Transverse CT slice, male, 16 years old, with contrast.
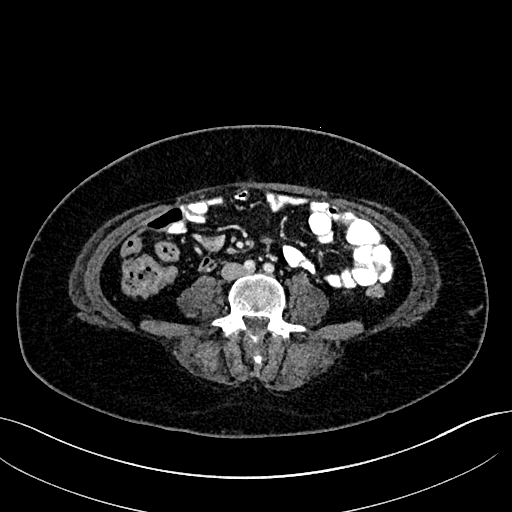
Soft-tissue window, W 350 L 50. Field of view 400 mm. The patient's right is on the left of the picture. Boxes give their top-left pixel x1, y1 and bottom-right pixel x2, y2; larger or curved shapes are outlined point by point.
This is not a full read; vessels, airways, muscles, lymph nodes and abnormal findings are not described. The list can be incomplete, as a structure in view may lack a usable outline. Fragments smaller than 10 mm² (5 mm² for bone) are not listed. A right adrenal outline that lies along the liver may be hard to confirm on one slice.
Anatomy:
Small intestine: outline [218, 196, 222, 197, 222, 203, 219, 205, 210, 205, 208, 207, 208, 210, 204, 214, 204, 223, 187, 222, 185, 224, 187, 231, 184, 233, 172, 234, 146, 230, 141, 235, 141, 249, 137, 253, 128, 254, 123, 257, 120, 255, 120, 248, 129, 235, 169, 208]; outline [160, 240, 173, 242, 178, 247, 180, 251, 178, 256, 179, 259, 177, 261, 164, 261, 157, 256, 154, 251, 154, 244]; outline [193, 233, 207, 237, 224, 234, 224, 243, 218, 251, 211, 252, 205, 249, 191, 235]; x1=234 y1=190 x2=249 y2=200; outline [266, 192, 327, 202, 368, 222, 385, 242, 391, 254, 393, 271, 390, 279, 384, 283, 380, 281, 368, 285, 359, 283, 351, 288, 344, 286, 337, 288, 328, 284, 324, 276, 338, 275, 346, 268, 353, 267, 355, 247, 346, 239, 347, 227, 333, 219, 331, 221, 333, 240, 330, 243, 321, 243, 316, 239, 308, 223, 311, 214, 309, 204, 286, 203, 274, 212, 266, 200, 264, 195]; outline [285, 245, 295, 248, 306, 257, 314, 266, 314, 271, 312, 273, 302, 266, 294, 267, 291, 265, 286, 260, 283, 254, 283, 246]; about 47.3 cm² on this slice. The large intestine is at outline [142, 253, 148, 254, 161, 266, 176, 267, 177, 273, 172, 284, 167, 285, 147, 298, 134, 300, 128, 297, 122, 290, 120, 283, 123, 273, 122, 264, 126, 258]; x1=198 y1=255 x2=210 y2=270; outline [374, 284, 380, 284, 383, 287, 384, 294, 381, 297, 373, 297, 366, 295, 366, 289]; about 13.6 cm² on this slice. Skeleton: outline [248, 274, 251, 276, 259, 274, 268, 276, 280, 285, 284, 298, 281, 318, 288, 324, 302, 326, 304, 328, 302, 331, 291, 330, 287, 337, 276, 334, 268, 329, 270, 320, 263, 315, 243, 315, 241, 318, 245, 329, 238, 328, 228, 334, 220, 325, 213, 324, 215, 320, 225, 318, 230, 313, 231, 308, 228, 299, 230, 291, 237, 280]; x1=254 y1=356 x2=261 y2=362. Outer skin contour at outline [241, 124, 294, 126, 342, 136, 414, 170, 449, 201, 477, 249, 485, 275, 488, 302, 487, 323, 479, 350, 452, 383, 400, 411, 339, 431, 221, 439, 128, 423, 103, 415, 59, 395, 30, 370, 20, 348, 16, 325, 18, 284, 30, 246, 58, 203, 83, 180, 133, 150, 178, 134].